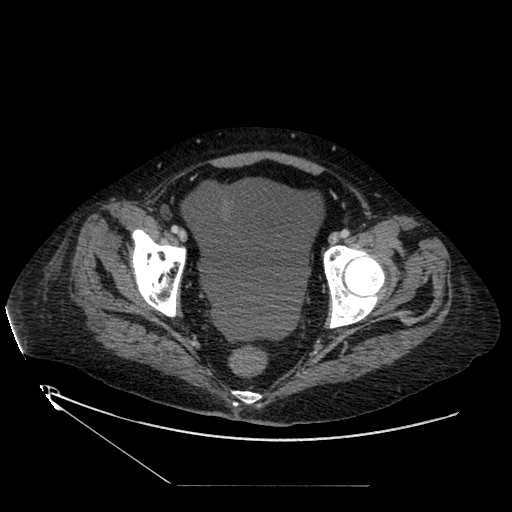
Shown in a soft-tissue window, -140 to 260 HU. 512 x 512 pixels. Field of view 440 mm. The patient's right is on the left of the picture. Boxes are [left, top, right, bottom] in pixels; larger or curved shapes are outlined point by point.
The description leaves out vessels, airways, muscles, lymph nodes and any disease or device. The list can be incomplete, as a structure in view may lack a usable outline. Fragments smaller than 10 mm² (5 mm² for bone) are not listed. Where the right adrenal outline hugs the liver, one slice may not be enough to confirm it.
CT, axial slice, boy, 16 years old, IV and oral contrast given.
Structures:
Rectum at [227, 345, 267, 378]. The left femoral head is at [345, 258, 383, 294]. Other bones at outline 136,229 142,229 157,244 165,241 171,246 182,247 185,250 184,264 178,283 176,313 173,316 168,316 152,307 139,292 132,265 132,254 135,246 132,234; outline 233,391 249,391 261,396 253,402 247,403 241,399 246,399 246,396 241,394 234,394 232,393; outline 336,245 345,246 352,250 363,251 361,255 349,260 338,276 345,293 357,298 365,298 367,296 377,298 377,301 371,311 360,320 331,328 329,326 332,311 331,294 324,270 324,253. Skin surface: outline 240,126 286,128 314,134 342,146 368,164 455,245 483,280 499,312 499,332 493,346 460,372 382,409 342,421 283,429 197,415 155,403 110,387 67,365 25,355 12,331 6,304 18,275 54,230 90,196 171,146 203,132.